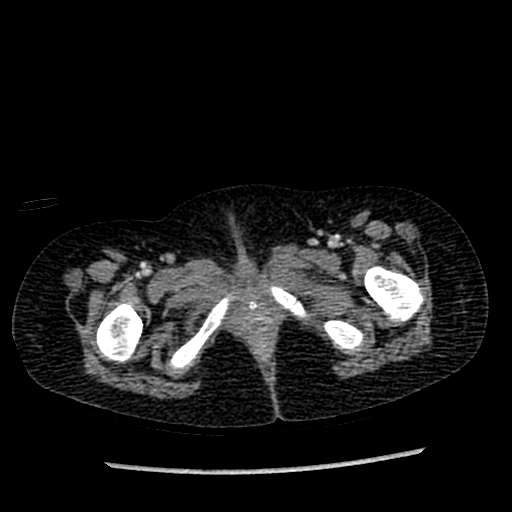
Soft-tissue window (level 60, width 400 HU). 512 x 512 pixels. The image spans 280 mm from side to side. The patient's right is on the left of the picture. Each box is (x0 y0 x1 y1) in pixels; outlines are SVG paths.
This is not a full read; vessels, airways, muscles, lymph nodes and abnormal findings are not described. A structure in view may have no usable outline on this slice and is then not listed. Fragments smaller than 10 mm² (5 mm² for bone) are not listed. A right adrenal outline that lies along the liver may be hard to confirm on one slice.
Axial CT, female, 8 years old, with intravenous and oral contrast.
Anatomy:
| Structure | Location |
|---|---|
| Upper right femur | (97 305 142 361) |
| Rectum | (246 326 274 353) |
| Upper left femur | (364 267 423 322) |
| Remaining bones | outline M225 298L227 300V305L223 316L219 321V324L206 338L195 356L188 363L182 367L174 366L171 362L174 354L200 330L212 310L217 304Z; outline M274 287L281 288L295 298V301L301 305L303 313L301 315L296 314L277 301L272 293V288Z; (325 320 362 348) |
| Body surface (skin) | outline M242 184H272L309 190L393 186L417 192L436 202L465 232L485 277L487 323L473 357L438 383L379 407L329 419L279 422L239 429L170 425L112 413L57 395L32 377L14 338L12 315L24 275L47 244L79 226L108 220L157 218L199 194Z |